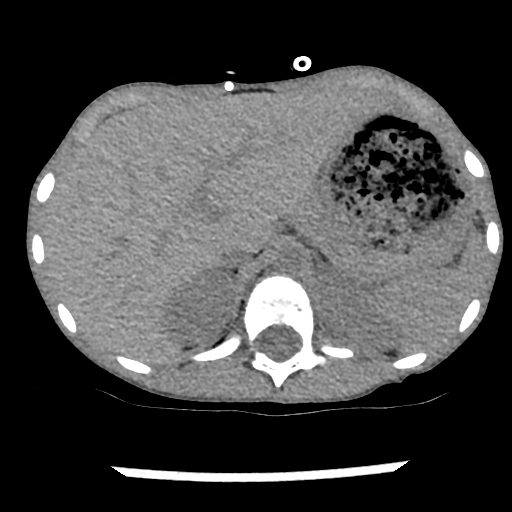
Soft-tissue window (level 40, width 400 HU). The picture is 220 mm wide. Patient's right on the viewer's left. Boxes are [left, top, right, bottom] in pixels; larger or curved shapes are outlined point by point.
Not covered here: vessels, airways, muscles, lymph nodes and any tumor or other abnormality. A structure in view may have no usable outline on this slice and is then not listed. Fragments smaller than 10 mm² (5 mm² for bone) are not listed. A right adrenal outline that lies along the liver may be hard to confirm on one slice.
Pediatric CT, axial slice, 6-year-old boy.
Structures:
[{"structure": "spinal canal", "location": ["[255, 325, 302, 362]"]},
{"structure": "liver", "location": ["outline 330,89 379,91 388,95 392,103 387,107 368,109 351,122 260,250 237,248 219,264 190,273 169,291 161,308 159,330 167,341 178,347 179,359 170,364 154,364 93,347 46,274 44,217 60,178 95,130 110,117 141,106 212,102 223,96"], "area": "92.7 cm²"},
{"structure": "spleen", "location": ["outline 475,231 483,236 484,241 482,277 456,329 435,348 402,354 399,350 400,326 375,296 376,291 390,284 456,268 462,261 467,238"], "area": "11.8 cm²"},
{"structure": "stomach", "location": ["outline 374,110 410,114 438,129 470,178 474,198 463,239 450,261 411,275 367,283 325,254 323,248 329,240 312,182 354,122 365,112"], "area": "38.9 cm²"},
{"structure": "pancreas", "location": ["outline 307,190 312,192 319,210 321,222 327,240 322,245 315,245 308,242 286,219 287,214"], "area": "2.4 cm²"},
{"structure": "right kidney", "location": ["outline 209,269 224,270 233,277 234,301 231,316 225,327 207,341 191,345 176,343 169,339 162,329 165,303 172,291 181,283"], "area": "8.0 cm²"},
{"structure": "left kidney", "location": ["outline 318,261 339,266 391,315 399,334 394,347 380,353 362,352 343,345 329,332 324,322 318,292 315,269"], "area": "8.9 cm²"},
{"structure": "bones", "location": ["[32, 235, 44, 263]", "[37, 173, 54, 201]", "[58, 304, 75, 331]", "[117, 356, 150, 373]", "[194, 338, 239, 360]", "outline 274,276 291,279 305,292 312,313 311,350 316,356 324,359 322,363 317,363 309,369 299,368 292,371 278,386 270,374 254,367 252,363 256,353 262,353 274,362 281,363 301,350 303,339 291,325 281,320 266,326 250,339 244,318 250,296 256,286", "[322, 346, 352, 357]", "[394, 353, 425, 368]", "[459, 300, 479, 331]", "[464, 151, 483, 176]", "[486, 222, 498, 252]"]},
{"structure": "skin surface", "location": ["outline 340,66 379,68 426,92 477,149 487,167 503,243 487,306 471,334 430,369 357,399 309,405 194,403 170,399 135,387 91,361 62,332 48,310 34,280 26,247 28,204 36,179 80,113 105,92 134,82 183,85 262,83 286,76 303,78 324,68"]}]